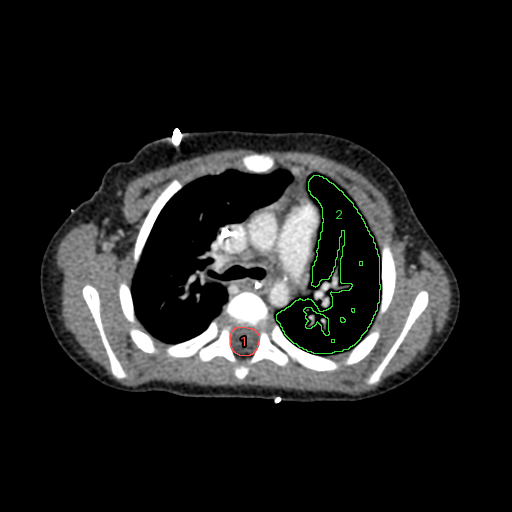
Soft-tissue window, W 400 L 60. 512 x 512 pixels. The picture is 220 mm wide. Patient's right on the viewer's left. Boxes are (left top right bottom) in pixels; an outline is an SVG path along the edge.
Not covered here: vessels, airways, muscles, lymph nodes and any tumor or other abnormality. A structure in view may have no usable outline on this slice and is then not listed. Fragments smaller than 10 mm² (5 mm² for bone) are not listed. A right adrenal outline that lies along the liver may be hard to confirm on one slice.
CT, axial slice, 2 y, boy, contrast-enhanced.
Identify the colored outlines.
1: spinal canal
2: left lung
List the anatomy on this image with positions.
Right lung: outline M230 170L250 176L279 172L281 192L270 203L251 210L244 219L216 225L214 237L192 256L199 265L175 287L182 291L171 305L190 299L198 304L202 299V289L207 284H218L225 291L226 298L202 331L182 341H165L154 335L136 314L132 287L144 249L160 213L184 187L206 176H219Z
Spinal canal: (230 327 259 355)
Esophagus: (239 280 268 295)
Thymus: (265 193 291 209)
Left lung: outline M313 175L326 178L353 203L373 237L379 256V302L371 323L354 345L332 353H313L299 347L284 334L276 320L278 312L299 298L311 299L320 311L325 310L332 305L331 291L348 290L352 285L340 282L343 230L331 275L317 286L311 285L312 266L323 221L322 208L308 190V181Z with a hole M306 307L328 319L327 335L317 321L310 328L305 326L308 320L303 310Z
Bones: outline M87 285L94 288L98 293L99 315L103 333L110 349L125 374L123 377H118L112 371L110 359L102 340L100 330L83 296L82 291Z; (119 284 133 321); (131 330 154 352); outline M174 181H176L180 185V187L169 197L159 210L136 259L134 256L135 246L140 230L152 206L162 193Z; outline M212 323L216 325V335L201 347L205 348L215 342L219 338L222 331L226 329L229 334V346L234 357L233 361L223 356H214L211 359L204 361L200 357L199 353L202 349L201 348H199L193 354L185 357H176L168 352L169 348L172 346L181 344L199 336L205 332Z; (227 292 267 324); (235 367 247 378); (244 156 272 171); outline M262 333L266 334L270 343L287 357V361L283 365H280L267 358H263L255 362L252 361L256 350L259 346L260 337Z; outline M276 326L282 335L295 347L314 356H318L329 360L333 362L336 367L331 370L319 371L309 368L302 364L292 357L272 338V331Z; (347 332 378 363); outline M422 291L426 292L428 296L426 306L407 331L393 355L382 370L378 379L371 383L369 381L370 378L382 363L400 336L413 303L418 294Z; (381 248 395 311)
Skin surface: outline M212 130L329 134L359 144L389 168L451 268L458 289V311L453 328L443 346L423 369L401 385L364 399L288 402L121 390L95 379L69 357L50 327L41 295L42 261L55 232L118 163L130 161L140 149L160 138L170 137L177 145L182 139L181 133Z